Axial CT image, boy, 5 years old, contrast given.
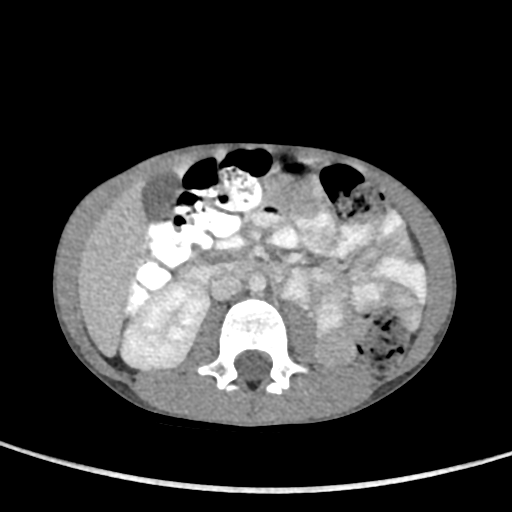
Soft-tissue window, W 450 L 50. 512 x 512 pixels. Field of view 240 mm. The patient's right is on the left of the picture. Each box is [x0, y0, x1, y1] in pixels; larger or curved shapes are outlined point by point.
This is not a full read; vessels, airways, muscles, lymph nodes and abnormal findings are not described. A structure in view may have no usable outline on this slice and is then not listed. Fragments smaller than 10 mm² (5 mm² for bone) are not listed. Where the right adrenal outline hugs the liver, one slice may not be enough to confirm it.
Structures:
| Organ or tissue | Where |
|---|---|
| Liver | outline 139,178 144,181 141,204 146,243 130,282 117,348 108,357 96,346 86,325 78,293 78,263 84,242 103,211; 16.7 cm² |
| Right kidney | outline 178,281 200,283 211,299 187,354 177,367 169,369 146,370 128,365 120,355 124,330 149,296; 12.5 cm² |
| Large intestine | outline 241,146 259,146 275,153 277,171 262,179 260,202 243,219 235,234 219,238 207,251 181,264 173,278 149,294 126,320 132,279 147,246 146,225 163,218 180,191 181,177 177,166 181,162; outline 333,161 351,164 372,178 385,191 388,200 378,212 361,222 352,224 342,223 336,217 328,206 324,190 317,178 319,168; outline 382,305 389,305 394,309 398,322 409,331 410,337 406,354 387,373 377,375 365,368 358,360 355,344 368,332 372,325 370,321 363,321 363,316; 36.1 cm² |
| Gallbladder | outline 168,169 174,170 179,176 179,188 169,203 163,216 156,219 147,219 143,208 143,194 146,180 151,172; 3.1 cm² |
| Duodenum | outline 196,259 209,263 224,261 250,261 257,263 279,262 289,266 289,272 280,287 277,287 272,280 260,270 252,272 245,281 242,281 232,273 218,273 209,280 207,287 196,280 177,279 176,274 178,270 183,265; 4.1 cm² |
| Small intestine | outline 277,174 294,180 303,180 313,174 326,206 342,225 361,224 388,204 400,213 427,279 424,306 415,332 400,322 393,305 381,303 361,317 369,327 354,343 354,360 346,365 324,366 316,357 318,330 313,309 302,302 284,300 279,295 291,268 317,264 320,262 318,257 299,249 257,243 249,250 246,259 208,261 199,258 218,240 228,240 241,230 245,218 265,197 263,181; 42.1 cm² |
| Stomach | outline 278,152 289,152 296,158 308,164 313,169 312,172 300,179 282,173 279,170 277,164; 1.5 cm² |
| Bones | outline 246,300 266,302 277,311 285,328 287,355 293,363 306,370 293,372 288,378 288,387 283,388 279,394 266,389 274,381 270,375 273,362 267,352 259,349 245,349 234,358 233,366 237,375 227,384 235,386 234,389 220,389 214,375 202,375 198,372 200,367 209,365 218,358 221,329 226,315 234,305 |
| Skin surface | outline 210,141 266,141 327,150 381,169 409,188 428,207 449,244 456,293 451,319 439,345 414,376 374,403 342,417 315,423 247,427 189,421 153,413 119,395 82,363 61,329 52,288 56,249 69,216 88,192 124,169 167,150 209,144 |